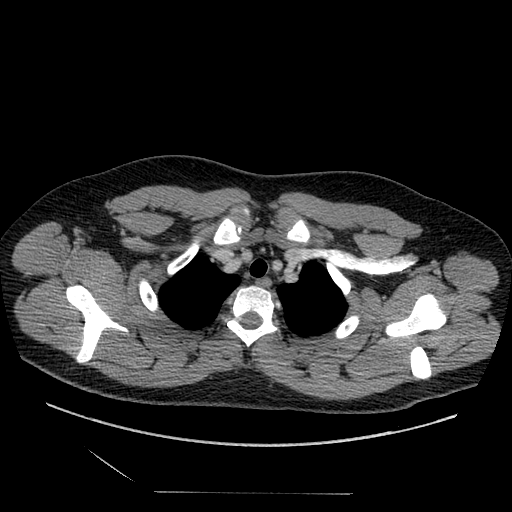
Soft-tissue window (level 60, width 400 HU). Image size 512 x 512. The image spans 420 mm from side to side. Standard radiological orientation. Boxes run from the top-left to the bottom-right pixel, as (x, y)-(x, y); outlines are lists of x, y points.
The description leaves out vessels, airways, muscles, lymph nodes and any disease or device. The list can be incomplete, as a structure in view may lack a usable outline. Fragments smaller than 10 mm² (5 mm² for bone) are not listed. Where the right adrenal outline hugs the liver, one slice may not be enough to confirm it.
Axial CT, 15 y, male, with intravenous and oral contrast.
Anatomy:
- Right lung: outline (200, 257) (208, 260) (220, 272) (233, 274) (239, 279) (239, 282) (221, 302) (217, 314) (210, 322) (196, 329) (190, 329) (172, 319) (162, 308) (160, 291) (183, 268)
- Spinal canal: (239, 311)-(261, 330)
- Esophagus: (255, 277)-(272, 287)
- Left lung: outline (309, 262) (318, 264) (327, 273) (339, 289) (346, 307) (343, 316) (326, 331) (301, 335) (295, 333) (286, 322) (284, 306) (278, 289) (284, 284) (298, 282) (302, 269)
- Bones: outline (76, 285) (85, 288) (109, 318) (127, 330) (123, 331) (109, 327) (104, 328) (101, 331) (91, 357) (85, 361) (79, 361) (77, 359) (83, 343) (83, 327) (85, 318) (82, 312) (71, 304) (66, 297) (66, 290) (69, 287); (140, 281)-(157, 310); outline (195, 241) (197, 243) (198, 248) (192, 258) (173, 273) (169, 273) (168, 266) (184, 252) (183, 249) (178, 248) (183, 246) (189, 246); (214, 218)-(239, 244); outline (250, 287) (260, 288) (269, 293) (273, 304) (271, 322) (276, 328) (276, 331) (274, 333) (265, 333) (247, 345) (228, 327) (227, 323) (230, 320) (235, 320) (246, 330) (254, 330) (263, 323) (262, 317) (252, 309) (237, 317) (233, 312) (233, 305) (238, 292) (243, 288); (238, 227)-(241, 232); (288, 220)-(309, 242); outline (327, 264) (339, 272) (349, 282) (350, 289) (346, 294) (330, 275) (327, 268); outline (352, 316) (357, 317) (357, 325) (348, 335) (339, 338) (336, 335) (337, 329) (345, 320); outline (426, 294) (432, 295) (437, 301) (439, 309) (445, 316) (444, 323) (436, 329) (425, 329) (407, 336) (394, 337) (388, 335) (386, 332) (387, 326) (407, 318) (410, 315) (416, 301) (421, 296); (410, 346)-(431, 378)
- Skin surface: outline (170, 154) (205, 158) (259, 174) (330, 170) (375, 174) (443, 202) (487, 225) (510, 249) (510, 290) (495, 344) (477, 381) (466, 389) (398, 411) (315, 413) (293, 409) (141, 405) (116, 401) (75, 389) (29, 365) (18, 349) (2, 295) (1, 235) (33, 203) (58, 186) (128, 162)